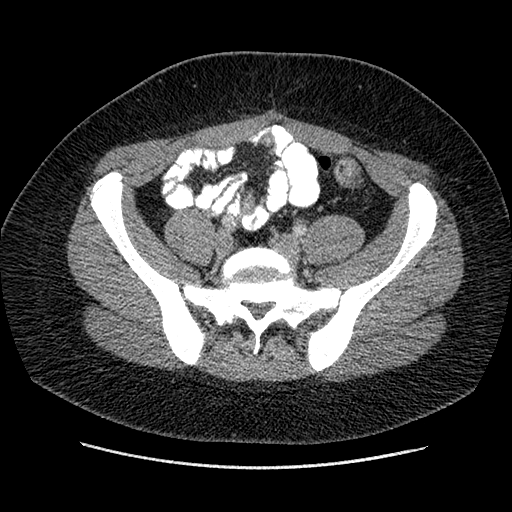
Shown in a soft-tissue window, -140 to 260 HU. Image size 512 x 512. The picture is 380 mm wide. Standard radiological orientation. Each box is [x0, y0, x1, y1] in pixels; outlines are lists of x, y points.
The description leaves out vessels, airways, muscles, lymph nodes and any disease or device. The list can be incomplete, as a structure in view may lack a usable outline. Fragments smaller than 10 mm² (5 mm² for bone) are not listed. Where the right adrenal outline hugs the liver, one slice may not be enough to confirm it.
Axial CT image, 14-year-old girl, IV and oral contrast given.
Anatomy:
- Small intestine: outline 272,124 286,129 315,160 318,196 310,207 286,204 262,226 249,230 194,207 173,207 164,199 161,189 164,174 182,152 197,147 224,150 237,146
- Large intestine: outline 321,154 328,155 336,159 352,158 357,160 361,165 363,173 363,181 361,185 349,188 342,186 331,172 322,168 318,163 317,159
- Bones: outline 111,172 121,176 121,213 132,245 151,268 177,284 183,298 186,284 222,290 236,280 259,283 289,277 294,286 303,290 333,287 338,288 342,295 349,287 379,275 393,262 406,234 410,212 409,189 415,183 423,185 436,204 435,225 425,245 364,304 347,346 327,367 315,370 311,366 309,340 311,333 321,329 335,315 338,304 330,308 321,307 294,328 282,317 272,321 259,335 259,347 254,353 255,334 243,318 234,315 230,322 220,325 206,307 186,298 185,305 204,334 199,356 194,364 189,364 173,352 161,323 159,302 121,254 91,205 94,185 with a hole 243,299 276,303 256,320 240,303; outline 256,247 276,250 279,254 287,259 287,263 290,269 289,271 287,273 279,274 279,271 274,267 255,265 251,269 245,267 238,270 232,275 231,279 224,279 223,266 225,262 232,255 238,252 248,248
- Skin surface: outline 233,51 330,54 379,66 404,79 440,106 464,128 485,156 510,217 510,293 487,363 474,387 460,400 422,419 348,441 318,445 199,443 166,439 115,425 53,396 31,377 14,338 1,293 1,225 16,198 56,145 103,105 172,64 205,54